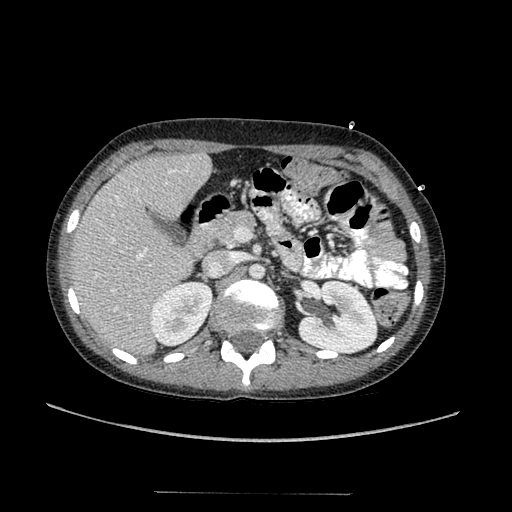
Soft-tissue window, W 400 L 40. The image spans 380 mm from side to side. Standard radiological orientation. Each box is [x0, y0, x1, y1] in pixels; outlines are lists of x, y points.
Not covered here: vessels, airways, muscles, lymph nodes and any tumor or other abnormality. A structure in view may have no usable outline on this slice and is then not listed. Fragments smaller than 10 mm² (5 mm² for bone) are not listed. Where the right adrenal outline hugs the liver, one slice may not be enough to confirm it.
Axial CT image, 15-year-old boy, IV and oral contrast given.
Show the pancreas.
Outline 244,210 249,211 255,219 255,226 253,231 245,226 239,225 235,227 232,232 238,245 232,246 225,244 219,239 217,235 220,222 229,213.
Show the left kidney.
Outline 330,280 338,280 351,285 366,300 375,319 377,330 375,339 368,346 354,352 342,353 310,344 300,336 300,322 307,315 313,314 331,326 339,316 338,310 333,305 326,304 321,297 322,284.
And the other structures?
Spinal canal: [232, 328, 264, 353]
Liver: outline 191,152 206,153 212,168 179,215 172,220 166,219 144,204 150,220 192,261 191,271 160,291 151,302 147,325 155,341 154,352 139,355 108,345 96,336 82,316 68,278 68,253 74,232 99,189 125,166 147,156
Gallbladder: outline 146,207 165,221 181,224 186,232 186,236 183,242 181,244 178,244 172,240 151,219
Duodenum: outline 217,192 228,194 231,198 232,207 217,222 210,249 198,258 194,259 185,249 185,242 192,230 198,205 206,196; [272, 233, 302, 272]
Small intestine: outline 262,166 275,169 321,209 329,187 350,181 363,182 371,195 389,206 391,223 406,244 409,285 404,289 382,284 370,288 342,278 305,276 303,243 311,234 318,234 324,248 335,255 348,254 354,243 343,230 326,219 298,227 286,216 287,229 269,236 248,196 251,174
Large intestine: outline 191,203 193,203 195,207 193,211 192,222 189,226 187,226 180,220 180,217; outline 287,155 336,170 348,170 350,177 344,181 327,184 322,187 317,194 312,195 299,189 292,180 280,170 279,161; [370, 287, 410, 328]
Right adrenal gland: [195, 273, 209, 282]
Right kidney: outline 187,282 200,282 209,287 211,304 207,315 197,330 185,341 176,345 162,343 155,336 150,326 152,307 166,290
Skeleton: [67, 210, 78, 231]; [68, 288, 79, 313]; outline 114,348 124,351 133,356 136,359 135,363 130,363 119,358 113,352; [164, 353, 183, 362]; outline 268,340 271,341 275,351 274,360 271,363 262,363 253,367 249,373 249,383 247,385 244,384 242,381 243,371 233,362 226,361 222,358 222,344 225,341 227,341 231,344 232,349 247,361 254,353 258,353 261,346; outline 238,281 241,281 251,286 267,286 274,293 277,300 277,305 275,307 268,309 247,301 240,301 234,297 235,295 233,293 230,295 225,295 225,291 232,284; [255, 319, 270, 329]; [316, 349, 337, 358]; [377, 337, 394, 352]; [410, 222, 420, 241]; [414, 281, 423, 304]
Outer skin contour: outline 185,118 247,118 350,126 378,141 401,164 422,190 437,220 443,242 445,277 439,308 427,334 395,371 369,387 329,399 204,401 158,395 122,385 101,373 78,353 56,317 46,277 48,242 58,207 76,177 113,138 143,124